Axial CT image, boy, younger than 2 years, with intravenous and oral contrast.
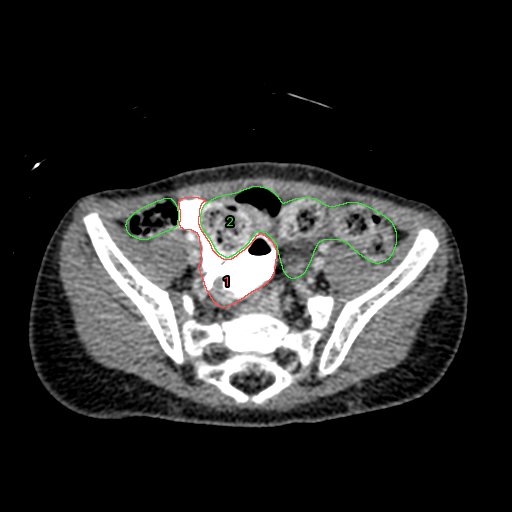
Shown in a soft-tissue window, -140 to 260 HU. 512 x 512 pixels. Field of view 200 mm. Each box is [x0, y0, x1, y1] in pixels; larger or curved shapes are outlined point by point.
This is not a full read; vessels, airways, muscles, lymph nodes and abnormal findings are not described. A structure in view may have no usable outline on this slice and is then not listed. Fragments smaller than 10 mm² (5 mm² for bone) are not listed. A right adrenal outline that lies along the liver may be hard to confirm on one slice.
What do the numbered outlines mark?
1: small bowel
2: large bowel
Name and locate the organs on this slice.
| Organ or tissue | Where |
|---|---|
| Large bowel | [125, 198, 178, 239]; outline 251,186 270,189 283,203 310,197 329,206 346,202 364,204 392,222 396,231 393,252 385,261 375,263 345,241 324,239 317,244 305,272 290,278 282,269 274,241 265,232 257,231 243,248 225,257 216,251 203,230 201,209 217,196 |
| Small bowel | outline 184,197 205,200 199,209 198,223 212,249 222,258 230,259 235,256 259,233 273,242 276,249 275,268 271,278 264,285 227,306 219,306 212,300 198,267 201,260 199,237 196,232 183,229 179,225 178,201 |
| Bone | outline 92,213 97,214 112,241 129,262 143,276 168,294 180,338 183,357 180,363 166,353 153,330 145,322 143,314 101,262 84,222 84,218; [183, 295, 193, 314]; outline 252,313 269,314 287,327 288,334 301,334 307,330 320,334 306,365 296,350 282,345 267,353 248,352 268,358 292,377 287,386 260,403 252,398 275,382 276,377 271,371 262,368 258,362 247,361 243,369 233,372 228,382 248,397 246,401 239,402 200,377 198,367 201,363 218,366 243,353 232,350 223,341 207,343 198,355 191,355 184,345 183,325 189,320 203,326 220,326 223,322; [307, 296, 333, 329]; outline 422,229 432,232 438,242 432,256 414,279 371,316 355,337 341,363 330,373 321,374 319,366 324,348 346,303 386,278 403,261 |
| Body surface (skin) | outline 247,161 288,161 319,166 418,201 444,219 455,238 463,265 467,312 459,347 442,378 425,394 400,405 338,419 271,427 213,426 153,418 100,419 76,413 60,404 45,389 34,369 28,343 28,318 42,257 65,213 80,199 100,191 146,184 197,168 |